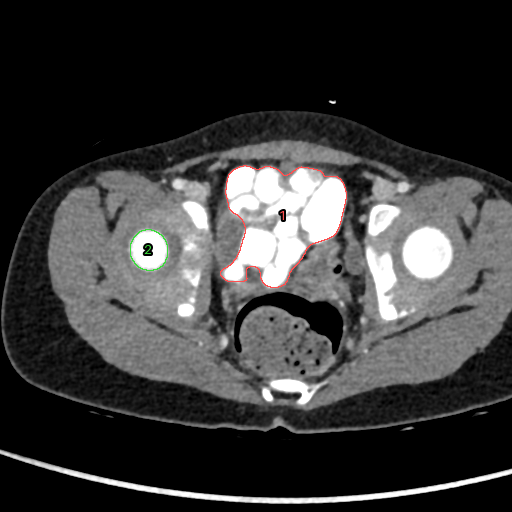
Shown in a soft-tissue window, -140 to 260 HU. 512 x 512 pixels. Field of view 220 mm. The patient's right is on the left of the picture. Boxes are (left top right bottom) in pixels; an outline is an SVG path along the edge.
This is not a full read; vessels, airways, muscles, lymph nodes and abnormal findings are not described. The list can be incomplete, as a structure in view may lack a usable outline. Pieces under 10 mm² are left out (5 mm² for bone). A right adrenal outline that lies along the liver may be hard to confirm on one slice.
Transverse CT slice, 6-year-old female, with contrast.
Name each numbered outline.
1: small intestine
2: right femoral head
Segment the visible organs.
- Right femoral head: (130 229 167 270)
- Gonads (ovaries): (216 214 242 266); (345 242 362 274)
- Small intestine: outline M243 165L256 169L270 166L284 175L301 166L313 168L325 176H337L345 187L346 199L336 233L311 244L289 273L285 284L278 287L265 285L254 266L246 269L244 281H227L220 275V271L236 257L245 232L242 220L229 209L225 194L228 174Z
- Rectum: outline M271 290H288L324 298L341 308L345 319L343 341L336 358L327 368L302 377H269L251 371L238 359L231 336L234 316L243 303Z
- Uterus and cervix: (231 283 259 295)
- Large intestine: (292 240 349 299)
- Left femoral head: (402 228 452 277)
- Other bones: (178 297 194 316); (183 201 207 229); (184 270 199 285); (262 390 271 400); (270 379 317 404); outline M368 247H370L378 257L386 252L389 254L396 280L384 294L386 296H391L389 302L393 305L396 312L399 314L404 310L406 312L404 315L390 320H386L381 316L379 311L376 286L366 256V250Z; (368 204 399 235)
- Outer skin contour: outline M262 110L336 114L405 144L510 178V401L407 427L338 433L271 431L238 435L104 411L46 392L17 372L1 351V277L22 223L38 197L61 176L96 158L161 142L222 118Z